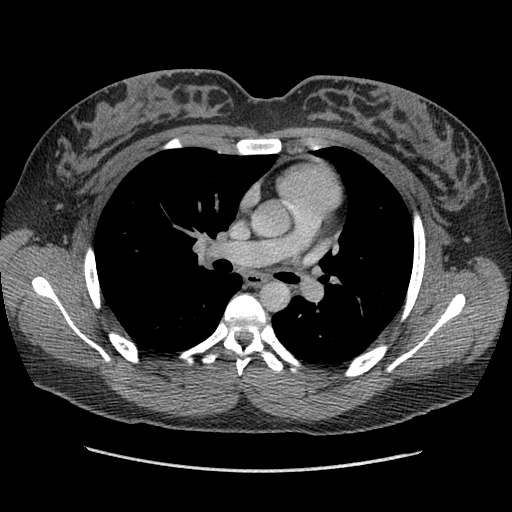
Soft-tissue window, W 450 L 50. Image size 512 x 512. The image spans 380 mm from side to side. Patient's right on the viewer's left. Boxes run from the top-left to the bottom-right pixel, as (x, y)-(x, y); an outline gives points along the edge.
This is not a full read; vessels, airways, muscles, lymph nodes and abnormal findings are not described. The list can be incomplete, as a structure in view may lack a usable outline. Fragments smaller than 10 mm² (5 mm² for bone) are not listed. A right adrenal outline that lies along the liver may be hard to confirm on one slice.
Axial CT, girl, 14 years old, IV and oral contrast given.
Structures:
Right breast: outline (177, 69) (209, 70) (226, 75) (247, 94) (250, 103) (248, 114) (237, 120) (184, 123) (126, 141) (114, 149) (59, 206) (42, 206) (23, 193) (20, 181) (30, 158) (50, 128) (64, 114) (126, 80)
Right lung: outline (180, 148) (204, 148) (228, 156) (253, 156) (255, 180) (241, 196) (235, 216) (227, 228) (212, 237) (192, 225) (188, 228) (175, 223) (157, 202) (171, 226) (194, 240) (189, 249) (197, 256) (199, 268) (214, 270) (217, 260) (226, 260) (231, 265) (231, 270) (226, 273) (238, 274) (241, 278) (239, 288) (225, 304) (217, 325) (204, 339) (185, 349) (166, 351) (141, 345) (118, 319) (100, 285) (94, 245) (100, 216) (120, 183) (147, 158) with a hole (216, 186) (220, 199) (217, 213) (213, 210) with a hole (197, 199) (202, 201) (201, 214) (197, 212)
Heart: outline (303, 154) (326, 163) (343, 187) (346, 212) (339, 232) (320, 254) (309, 261) (267, 265) (247, 260) (236, 251) (232, 241) (234, 220) (246, 193) (270, 168)
Spinal canal: (237, 332)-(251, 342)
Esophagus: (244, 272)-(267, 286)
Left lung: outline (333, 146) (362, 157) (395, 189) (409, 214) (413, 250) (405, 294) (387, 324) (353, 357) (345, 361) (317, 363) (298, 357) (278, 338) (274, 330) (274, 315) (286, 308) (295, 296) (316, 306) (324, 298) (327, 285) (320, 278) (327, 273) (320, 266) (320, 261) (328, 253) (335, 256) (340, 250) (338, 241) (348, 215) (348, 192) (342, 175) (330, 159) (317, 154) (319, 150) with a hole (329, 274) (336, 275) (344, 285) (328, 284) with a hole (355, 295) (362, 300) (363, 317) (359, 314); (277, 272)-(296, 283)
Left breast: outline (322, 77) (345, 77) (385, 84) (422, 98) (455, 119) (482, 147) (495, 174) (500, 191) (495, 209) (471, 223) (449, 219) (440, 211) (421, 177) (398, 158) (350, 131) (320, 124) (292, 123) (286, 112) (290, 94) (303, 82)
Bones: outline (38, 276) (45, 279) (50, 285) (58, 301) (77, 329) (89, 340) (99, 346) (109, 357) (109, 360) (106, 361) (97, 349) (75, 332) (67, 322) (60, 308) (51, 298) (38, 294) (32, 285) (32, 280); (84, 251)-(99, 307); outline (111, 334) (116, 334) (133, 344) (136, 350) (136, 361) (133, 362) (128, 360) (117, 350) (110, 340); (166, 139)-(180, 147); outline (221, 323) (227, 328) (229, 333) (231, 331) (233, 332) (234, 339) (241, 348) (241, 354) (232, 349) (227, 348) (224, 345) (226, 338) (223, 337) (203, 351) (191, 353) (186, 357) (182, 355) (184, 352) (197, 346) (210, 337) (216, 331); (203, 355)-(214, 362); (225, 294)-(265, 322); (234, 326)-(240, 330); (236, 358)-(249, 374); (237, 139)-(281, 154); outline (267, 325) (271, 328) (278, 342) (296, 361) (295, 364) (284, 359) (268, 342) (261, 338) (260, 341) (263, 347) (259, 351) (253, 350) (248, 353) (245, 351) (254, 338) (254, 334) (247, 328) (248, 326) (255, 326) (259, 334); outline (267, 352) (272, 354) (282, 365) (282, 368) (279, 371) (271, 368) (264, 359) (264, 354); outline (382, 346) (385, 348) (383, 355) (369, 369) (357, 375) (347, 375) (348, 370) (356, 358); outline (457, 294) (462, 294) (465, 300) (460, 312) (443, 323) (428, 338) (427, 341) (424, 342) (409, 357) (400, 362) (389, 371) (387, 369) (392, 363) (399, 357) (413, 349) (425, 338); outline (416, 217) (421, 222) (424, 234) (424, 267) (421, 283) (415, 301) (408, 314) (403, 318) (404, 310) (408, 299) (408, 288) (412, 276) (412, 269) (414, 263) (414, 221)
Skin surface: outline (178, 68) (217, 70) (259, 98) (284, 94) (312, 76) (376, 80) (404, 88) (436, 103) (479, 139) (497, 173) (510, 221) (510, 294) (491, 354) (475, 386) (465, 398) (404, 423) (364, 433) (216, 433) (111, 421) (76, 407) (34, 382) (18, 349) (1, 294) (1, 219) (8, 199) (39, 139) (69, 108) (114, 82) (147, 72)